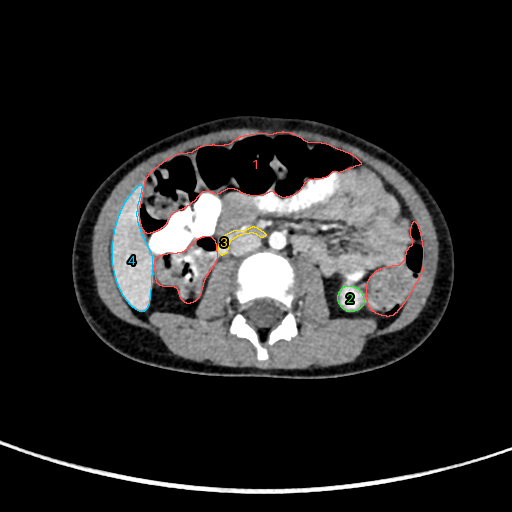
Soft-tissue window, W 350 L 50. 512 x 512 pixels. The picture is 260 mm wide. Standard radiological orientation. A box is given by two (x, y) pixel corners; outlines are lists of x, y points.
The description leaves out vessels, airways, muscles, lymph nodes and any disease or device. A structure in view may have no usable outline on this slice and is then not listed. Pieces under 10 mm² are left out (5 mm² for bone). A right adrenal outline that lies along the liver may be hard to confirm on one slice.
Axial CT, 5 y, girl, contrast given.
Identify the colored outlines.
1: large intestine
2: left kidney
3: duodenum
4: liver
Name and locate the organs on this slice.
Liver: outline (139, 184) (142, 185) (142, 188) (137, 205) (137, 221) (152, 255) (150, 299) (144, 311) (132, 307) (122, 295) (112, 265) (112, 241) (117, 218) (124, 202)
Large intestine: outline (282, 131) (308, 142) (329, 144) (352, 154) (361, 164) (340, 172) (333, 171) (326, 177) (309, 179) (297, 193) (286, 197) (272, 191) (249, 195) (233, 188) (217, 194) (203, 191) (189, 205) (174, 212) (163, 227) (144, 232) (138, 215) (144, 181) (163, 161) (203, 145) (223, 145) (244, 135); outline (202, 236) (211, 236) (215, 240) (217, 259) (204, 280) (199, 297) (193, 302) (186, 303) (180, 298) (175, 287) (162, 286) (156, 282) (154, 259) (162, 254) (181, 252); outline (413, 221) (418, 225) (423, 246) (421, 274) (411, 293) (397, 312) (389, 316) (375, 313) (370, 309) (366, 300) (367, 281) (376, 270) (398, 265) (404, 259) (406, 250) (412, 244) (410, 227)
Small intestine: outline (353, 169) (369, 170) (378, 177) (397, 202) (401, 214) (409, 221) (410, 239) (399, 262) (370, 269) (354, 283) (344, 282) (337, 272) (326, 278) (313, 260) (295, 250) (290, 243) (292, 234) (316, 236) (324, 240) (328, 255) (345, 254) (358, 230) (342, 220) (262, 213) (224, 233) (199, 235) (179, 251) (154, 253) (150, 247) (150, 237) (204, 193) (220, 196) (234, 192) (254, 198) (273, 193) (286, 199) (299, 194) (310, 181)
Duodenum: outline (252, 226) (257, 227) (266, 235) (260, 237) (252, 232) (238, 235) (230, 241) (226, 253) (222, 255) (219, 253) (218, 244) (222, 236) (233, 230) (245, 230)
Left kidney: (337, 286)-(364, 311)
Skeleton: outline (238, 315) (240, 315) (245, 320) (245, 323) (254, 331) (258, 344) (267, 353) (266, 359) (258, 358) (257, 348) (247, 338) (239, 337) (235, 333) (231, 332) (230, 329) (232, 323) (235, 317); (237, 252)-(293, 306); outline (289, 314) (293, 316) (295, 321) (295, 327) (297, 332) (296, 334) (288, 340) (278, 339) (271, 344) (269, 342) (270, 334) (281, 324) (285, 317)
Outer skin contour: outline (231, 116) (305, 119) (340, 128) (392, 154) (427, 187) (449, 229) (453, 248) (453, 282) (441, 319) (412, 352) (383, 367) (339, 377) (202, 375) (163, 369) (130, 359) (108, 346) (93, 331) (78, 304) (72, 275) (74, 238) (88, 201) (118, 166) (150, 144) (197, 124)